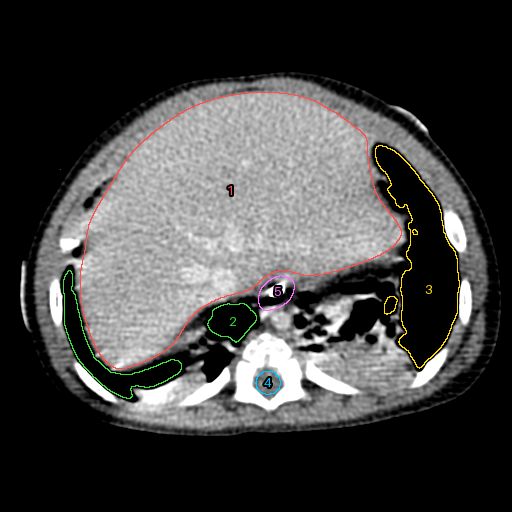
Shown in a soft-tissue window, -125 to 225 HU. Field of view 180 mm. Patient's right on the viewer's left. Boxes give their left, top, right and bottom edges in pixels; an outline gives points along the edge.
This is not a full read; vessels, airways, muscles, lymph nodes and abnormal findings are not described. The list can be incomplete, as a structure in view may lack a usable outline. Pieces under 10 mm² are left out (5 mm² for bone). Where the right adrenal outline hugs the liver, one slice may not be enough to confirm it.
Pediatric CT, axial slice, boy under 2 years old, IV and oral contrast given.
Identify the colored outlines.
1: liver
2: right lung
3: left lung
4: vertebral canal
5: esophagus
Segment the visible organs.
- Right lung: outline (68, 270) (72, 273) (71, 289) (75, 294) (82, 329) (93, 356) (97, 360) (111, 372) (131, 374) (174, 359) (181, 363) (180, 371) (154, 386) (132, 386) (130, 398) (122, 397) (110, 391) (93, 377) (77, 358) (64, 325) (63, 279); left=207, top=303, right=256, bottom=342
- Liver: outline (248, 92) (303, 96) (336, 112) (359, 129) (367, 140) (375, 191) (396, 220) (401, 235) (380, 255) (343, 269) (318, 275) (275, 271) (246, 291) (221, 297) (202, 307) (163, 352) (136, 365) (115, 368) (96, 349) (81, 305) (80, 269) (90, 219) (126, 158) (151, 133) (194, 105)
- Vertebral canal: left=255, top=371, right=280, bottom=394
- Esophagus: left=258, top=275, right=294, bottom=310
- Left lung: outline (378, 145) (398, 153) (432, 193) (439, 205) (443, 231) (457, 258) (457, 313) (441, 347) (419, 368) (398, 342) (406, 332) (401, 321) (400, 287) (402, 274) (411, 267) (406, 251) (410, 244) (408, 223) (412, 219) (407, 206) (396, 205) (387, 190) (390, 181) (375, 157); left=384, top=296, right=397, bottom=314
- Bone: left=50, top=280, right=61, bottom=324; left=60, top=237, right=80, bottom=250; outline (77, 363) (115, 400) (113, 401) (106, 399) (92, 389) (78, 373) (75, 367); outline (225, 368) (227, 368) (229, 372) (229, 379) (216, 393) (198, 403) (189, 405) (179, 404) (188, 395) (192, 394) (204, 384) (213, 382); outline (264, 333) (281, 339) (288, 346) (291, 351) (289, 356) (299, 364) (301, 371) (299, 384) (304, 393) (302, 397) (284, 401) (272, 409) (267, 409) (253, 402) (240, 401) (235, 397) (238, 363) (247, 361) (243, 357) (247, 345) (251, 341) (257, 340) with a hole (266, 354) (269, 355) (268, 364) (278, 369) (284, 381) (284, 386) (270, 400) (264, 398) (251, 385) (255, 370) (264, 364); left=306, top=360, right=357, bottom=393; left=412, top=350, right=446, bottom=386; left=445, top=211, right=465, bottom=251; left=460, top=280, right=471, bottom=323
- Body surface (skin): outline (286, 71) (334, 78) (406, 110) (448, 156) (471, 189) (493, 240) (501, 286) (499, 331) (483, 371) (463, 394) (441, 405) (383, 421) (335, 429) (229, 436) (168, 435) (127, 429) (88, 417) (74, 407) (47, 377) (26, 328) (22, 309) (22, 265) (54, 193) (84, 149) (109, 124) (158, 92) (202, 78)